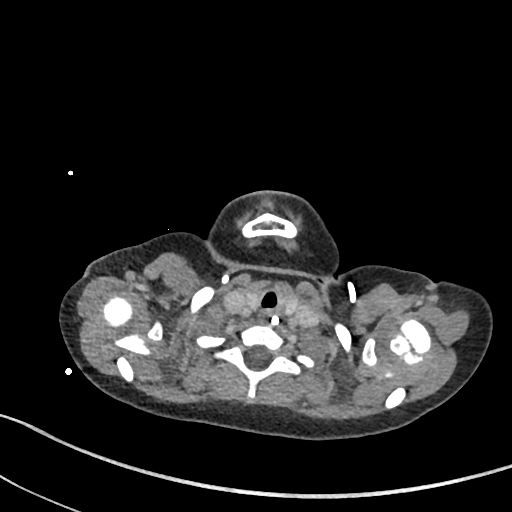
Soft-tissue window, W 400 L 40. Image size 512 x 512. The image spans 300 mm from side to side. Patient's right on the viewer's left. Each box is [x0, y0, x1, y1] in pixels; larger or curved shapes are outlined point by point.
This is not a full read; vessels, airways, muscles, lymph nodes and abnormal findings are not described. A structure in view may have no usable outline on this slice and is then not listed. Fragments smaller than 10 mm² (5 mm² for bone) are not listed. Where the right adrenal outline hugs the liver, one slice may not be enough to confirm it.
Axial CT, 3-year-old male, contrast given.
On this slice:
[{"structure": "spinal canal", "location": ["[244, 345, 271, 370]"]},
{"structure": "esophagus", "location": ["[258, 309, 287, 329]"]},
{"structure": "bones", "location": ["[104, 298, 131, 325]", "[117, 336, 147, 353]", "[118, 358, 133, 379]", "[148, 324, 161, 339]", "[192, 288, 213, 310]", "[198, 336, 222, 347]", "outline 232,348 239,349 244,365 249,370 255,372 265,370 276,358 280,356 294,363 299,370 296,373 287,371 275,371 261,378 255,384 254,393 251,396 249,394 250,380 247,375 235,364 216,355 218,353", "[242, 326, 281, 349]", "[243, 214, 295, 237]", "[299, 356, 312, 366]", "[336, 325, 350, 349]", "[363, 340, 375, 365]", "[386, 388, 404, 407]", "[390, 320, 429, 363]"]},
{"structure": "skin surface", "location": ["outline 263,190 288,192 310,204 332,236 345,266 382,265 408,270 465,286 485,300 492,316 489,344 477,368 458,391 419,418 390,431 345,439 306,440 160,417 113,398 75,367 62,336 59,313 64,296 90,264 106,254 164,234 201,234 228,203 244,194"]}]